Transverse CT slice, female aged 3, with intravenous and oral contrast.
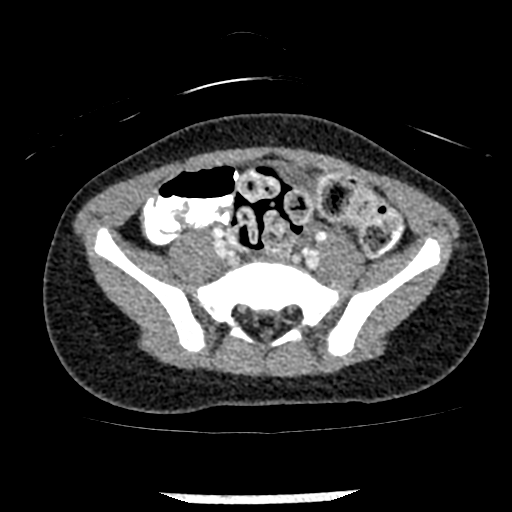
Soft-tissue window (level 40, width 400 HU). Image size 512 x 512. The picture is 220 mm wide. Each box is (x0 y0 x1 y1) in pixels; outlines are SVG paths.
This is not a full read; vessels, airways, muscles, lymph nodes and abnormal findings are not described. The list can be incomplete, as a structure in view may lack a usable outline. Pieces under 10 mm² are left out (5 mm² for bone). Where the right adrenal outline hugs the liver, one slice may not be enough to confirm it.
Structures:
Large intestine at outline M262 161L275 164L286 178L312 196L317 192L321 176L329 171L358 177L403 217L405 228L400 239L384 254L369 259L351 226L329 221L315 210L287 260L238 251L228 241L227 225L191 229L159 246L143 236L141 217L144 203L171 173L229 162L238 167L241 175L249 166Z; 30.5 cm². Urinary bladder at (281 162 314 192). Bones at outline M101 228L107 230L114 243L135 266L158 281L173 286L184 295L191 313L202 331L203 346L200 349L197 351L186 349L180 343L178 333L168 312L154 294L134 277L96 252L94 246L98 231Z; outline M251 264L295 268L319 285L335 292L337 300L314 325L303 322V311L295 303L278 310L254 309L238 303L232 307L230 315L249 341L235 337L230 334L231 327L227 322L218 321L207 311L199 299V290L219 281L229 272Z; (273 330 300 345); outline M429 238L435 240L439 246V261L405 281L378 303L361 325L353 346L347 353L343 355L331 353L328 349V337L349 302L364 296L399 273L416 256Z. Skin surface: outline M266 112L305 114L341 124L388 150L455 196L478 232L487 263L488 304L474 344L462 361L433 385L380 402L224 406L165 415L132 411L96 397L65 369L53 348L45 322L44 269L64 210L76 193L99 173L174 131L221 116Z.